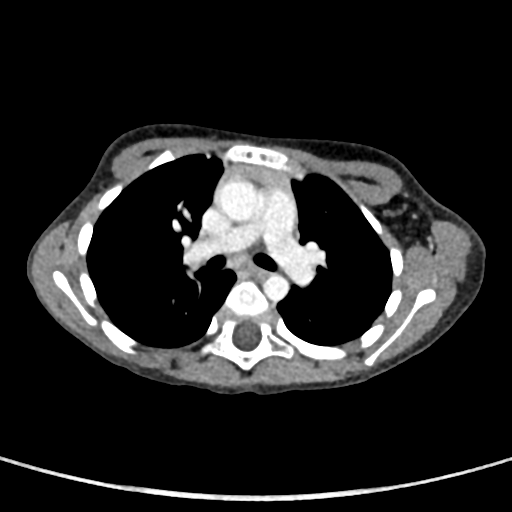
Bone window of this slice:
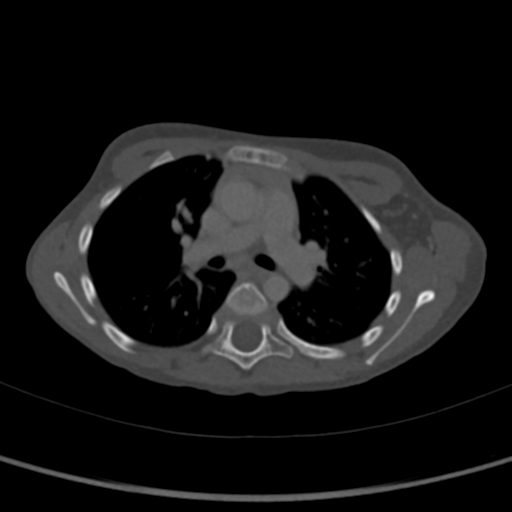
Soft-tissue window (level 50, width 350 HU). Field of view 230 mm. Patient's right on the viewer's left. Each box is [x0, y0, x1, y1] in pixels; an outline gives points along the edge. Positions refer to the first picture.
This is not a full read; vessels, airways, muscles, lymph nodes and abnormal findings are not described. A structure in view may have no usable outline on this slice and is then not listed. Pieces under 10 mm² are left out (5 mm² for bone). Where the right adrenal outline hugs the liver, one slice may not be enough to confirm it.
Axial CT, male, 2 years old, contrast given.
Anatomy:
| Label | Position |
|---|---|
| Right lung | outline 193,155 216,158 222,171 196,233 183,233 179,240 183,270 192,279 210,259 221,256 223,267 235,275 235,280 201,336 179,346 149,345 125,333 104,309 88,269 88,248 98,219 124,189 158,166 with a hole 181,201 191,215 190,222 177,209 with a hole 175,217 182,226 180,233 171,227 171,220 |
| Thymus | outline 236,163 252,164 264,168 281,171 289,178 289,183 287,186 282,186 275,183 258,181 249,177 240,176 230,179 219,185 218,183 220,178 227,168 |
| Spinal canal | [232, 320, 260, 350] |
| Esophagus | [248, 264, 270, 281] |
| Left lung | outline 309,176 326,178 345,194 386,249 391,265 389,294 383,308 362,333 339,343 312,343 299,337 288,328 278,310 280,302 293,288 307,289 320,274 319,268 328,269 327,250 313,239 301,241 300,215 293,185 |
| Bones | outline 56,272 59,272 64,276 80,306 94,320 92,324 85,319 79,307 57,285 54,280 54,274; [78, 224, 91, 252]; [80, 275, 95, 303]; [99, 187, 119, 207]; [102, 322, 132, 351]; [153, 152, 171, 165]; outline 227,322 233,324 232,343 236,348 245,352 251,351 259,345 262,339 263,325 269,327 272,336 282,345 287,344 289,346 290,344 280,336 277,330 278,323 282,322 297,338 316,346 336,348 342,352 342,355 334,359 318,359 306,355 293,347 289,356 271,354 258,360 250,367 244,368 234,361 207,349 216,344 222,327; [209, 320, 217, 332]; [226, 282, 267, 314]; [228, 146, 285, 168]; [362, 325, 382, 346]; [364, 210, 380, 231]; outline 424,290 433,291 433,299 417,308 406,325 393,338 392,341 379,353 371,363 368,363 367,360 389,339 395,335 413,309 418,295; [386, 291, 401, 314]; [391, 250, 401, 273] |
| Skin surface | outline 160,123 192,124 264,136 348,141 391,155 432,195 467,221 479,236 485,263 474,299 457,321 427,348 383,373 342,387 273,394 217,393 155,381 112,363 70,334 48,313 31,285 28,259 40,235 83,188 109,146 133,129 |